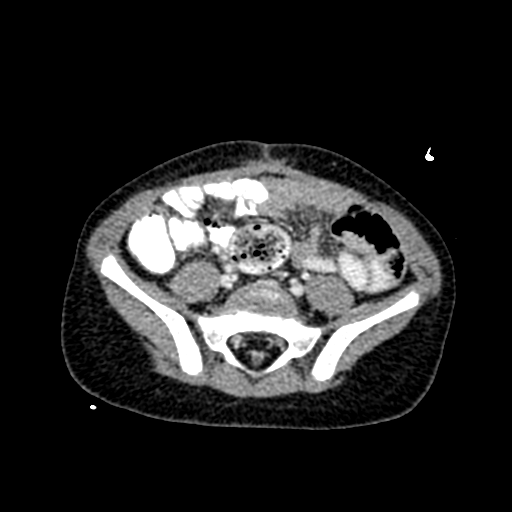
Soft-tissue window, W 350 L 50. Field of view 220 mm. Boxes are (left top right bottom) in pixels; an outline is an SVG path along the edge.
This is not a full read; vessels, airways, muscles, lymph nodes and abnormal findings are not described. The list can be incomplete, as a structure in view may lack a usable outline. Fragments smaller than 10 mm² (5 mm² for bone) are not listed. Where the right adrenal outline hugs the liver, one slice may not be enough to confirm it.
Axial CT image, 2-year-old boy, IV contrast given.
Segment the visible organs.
[{"structure": "large bowel", "location": ["outline M153 203L159 204L165 211L167 234L177 258L172 271L160 276L145 271L134 260L126 247V234L132 221L141 210Z", "outline M254 222L276 224L284 229L292 239V248L287 260L278 268L263 275L242 273L234 266L229 257L228 243L232 233L238 226Z"], "area": "area 10.0 cm²"},
{"structure": "small bowel", "location": ["outline M265 175L288 177L337 190L377 207L392 223L405 248L407 268L401 282L389 291L364 295L355 291L337 273L294 268L291 264L294 241L303 240L315 225L321 227V252L332 258L340 251L341 243L330 233L334 215L316 209L295 211L287 219L242 217L230 233L225 250L220 253L202 248L181 254L175 251L161 193L180 185Z"], "area": "area 28.0 cm²"},
{"structure": "bone", "location": ["outline M109 255L113 256L128 278L144 293L183 318L198 348L201 361L200 371L196 374H189L183 370L174 338L165 322L148 305L102 273V262Z", "outline M237 311L282 319L292 318L305 327L318 328L320 333L311 348L302 355L292 357L282 366L267 371L288 348V341L270 331H238L225 340V345L240 366L234 365L228 362L220 351L212 349L206 342L198 318H213L225 314L234 315Z", "outline M410 292H414L418 296L417 303L414 306L374 323L361 331L345 347L336 362L332 374L324 380L316 379L312 373L316 361L332 335L339 328L344 325L364 320L383 311Z"]},
{"structure": "body surface (skin)", "location": ["outline M231 140L302 143L339 153L398 191L440 234L454 270L453 313L434 380L423 398L408 412L380 423L329 430L193 425L147 417L101 401L83 389L71 375L61 345L62 305L78 238L92 211L116 189L150 168L196 148Z"]}]